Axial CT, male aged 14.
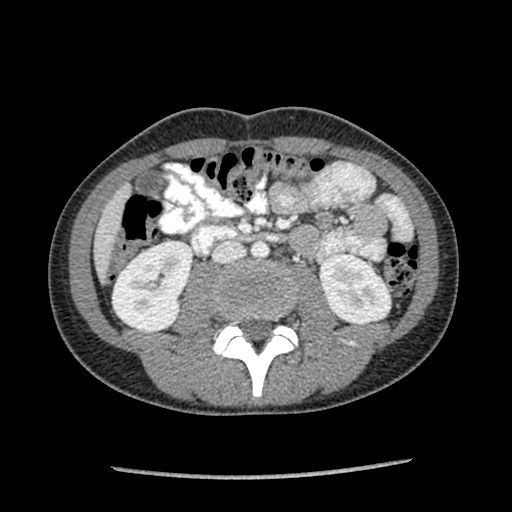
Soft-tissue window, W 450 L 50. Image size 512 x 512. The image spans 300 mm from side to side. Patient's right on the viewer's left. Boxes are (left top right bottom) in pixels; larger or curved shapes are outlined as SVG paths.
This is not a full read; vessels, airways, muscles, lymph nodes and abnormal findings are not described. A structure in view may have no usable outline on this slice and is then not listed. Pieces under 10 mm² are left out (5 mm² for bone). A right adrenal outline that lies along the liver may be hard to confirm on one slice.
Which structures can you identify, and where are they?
Liver: outline M126 182L129 183L130 191L123 206L111 248L105 280L102 283L94 254L96 229L102 212L109 199Z; about 5.6 cm² on this slice
Large intestine: outline M133 193H137L150 201H158L162 204L163 209L156 222L158 234L150 243L132 254L110 275L111 263L124 211Z; outline M248 144L273 149L283 154L321 156L326 160L327 166L305 179L295 181L276 177L262 165L249 199L240 202L229 197L184 162L198 154L216 157L227 150L237 152Z; (382 241 419 298); about 27.5 cm² on this slice
Right kidney: outline M167 241L182 242L192 250L189 273L178 295L177 315L173 323L164 329H138L118 317L112 305V291L121 271L135 257Z; about 18.2 cm² on this slice
Gallbladder: (136 171 163 194); about 1.7 cm² on this slice
Small intestine: outline M337 160L352 162L371 172L377 181L375 194L388 192L397 195L413 223L411 241L396 239L388 231L385 233L384 253L378 262L350 251H337L316 263L289 246L290 234L297 226H312L325 232L349 227L352 224L349 213L338 206L295 214L273 212L268 215L209 217L183 233H166L160 229L159 221L166 209L158 197L167 186L161 168L164 162L181 163L226 199L244 206L252 200L263 170L268 187L275 182L300 184L325 171Z; about 44.3 cm² on this slice
Duodenum: outline M207 224H221L230 226L244 235L272 232L285 234L288 237L286 241L282 243H275L264 239H257L252 241L225 239L218 242L206 255L201 256L198 255L194 249L191 235L193 231L198 227Z; about 4.8 cm² on this slice
Left kidney: outline M339 254H348L361 259L380 277L390 299L389 311L385 317L355 323L345 321L336 314L324 291L320 270L328 258Z; about 12.4 cm² on this slice
Skeleton: outline M229 325L237 327L241 331L243 338L249 343L257 355L264 350L275 335L274 330L279 326L290 328L296 335L297 344L289 338L287 339L293 346L291 350L279 353L272 358L267 367L259 396H255L252 392V377L245 362L239 358H231L218 354L213 349L216 342L215 338Z
Outer skin contour: outline M286 106L323 110L367 130L409 160L439 194L455 230L459 261L455 305L440 341L417 367L391 385L344 405L304 413H185L145 403L104 384L70 352L58 331L50 305V245L66 202L85 177L113 151L170 114L200 107L253 113Z